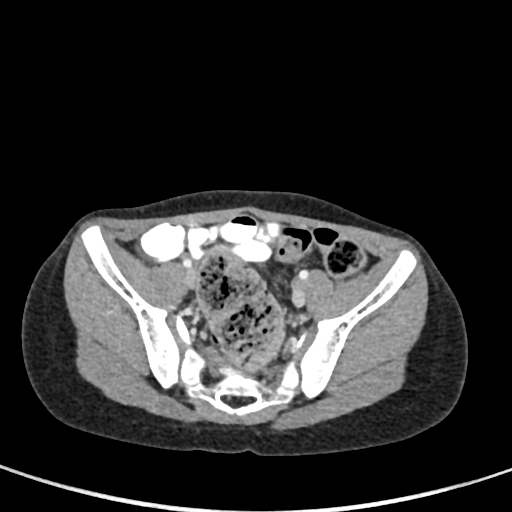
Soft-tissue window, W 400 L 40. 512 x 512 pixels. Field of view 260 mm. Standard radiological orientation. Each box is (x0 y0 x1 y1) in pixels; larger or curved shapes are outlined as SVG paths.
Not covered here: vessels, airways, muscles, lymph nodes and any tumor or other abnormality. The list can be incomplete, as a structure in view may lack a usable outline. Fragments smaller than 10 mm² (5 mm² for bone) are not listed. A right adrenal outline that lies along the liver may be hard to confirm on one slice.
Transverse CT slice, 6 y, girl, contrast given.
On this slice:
[{"structure": "small intestine", "location": ["outline M241 213L250 214L261 221L280 223L273 254L268 260L247 261L225 241H217L209 246L197 264L189 257H177L152 264L142 259L136 251V239L158 223L171 220L191 228L208 227Z"]},
{"structure": "large intestine", "location": ["outline M219 242H224L263 277L281 309L283 337L275 356L267 350L249 351L240 355L233 365L211 339L195 284L202 256Z", "outline M283 224L335 228L343 237L357 242L364 249L367 263L354 273L340 278H331L324 268L323 254L315 244L297 263L289 264L278 261L274 257L280 228Z"]},
{"structure": "rectum", "location": ["(238 352 273 372)"]},
{"structure": "bones", "location": ["outline M92 226L98 227L113 262L136 293L151 306L166 312L165 323L177 346L179 357L177 380L168 387L160 383L150 367L134 310L104 279L92 261L82 239V234Z", "(176 317 189 343)", "outline M187 350H192L203 361L198 377L199 383L204 387L213 386L217 388L227 377L225 370L229 368L244 378L261 382L277 390L291 364L297 373L298 382L292 388L293 393L287 401L280 404L273 403L256 411L240 415L235 412L229 413L215 407L205 399L194 398L190 395L188 385L180 374Z with a hole M224 393L253 395L257 399L248 406L233 410L220 400L219 397Z", "outline M404 250L410 252L415 259L412 270L386 301L354 324L325 386L316 395L309 397L301 385V363L316 337L318 323L325 319L339 317L363 301L378 286Z"]},
{"structure": "skin surface", "location": ["outline M207 190L301 193L401 230L415 239L453 292L465 324L466 374L459 397L449 413L425 431L391 445L341 455L290 459L247 453L142 447L91 435L57 419L35 393L22 353L24 305L38 270L72 226L87 214Z"]}]